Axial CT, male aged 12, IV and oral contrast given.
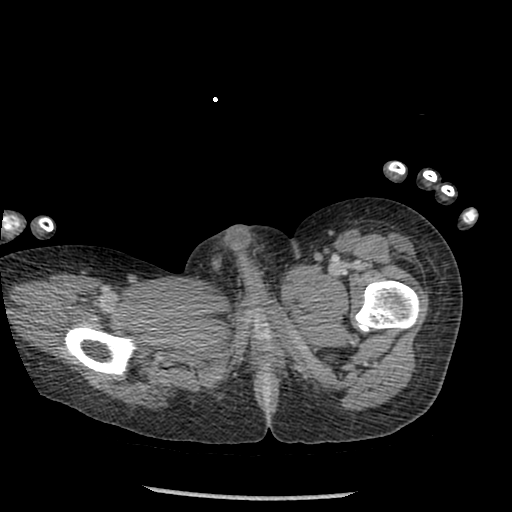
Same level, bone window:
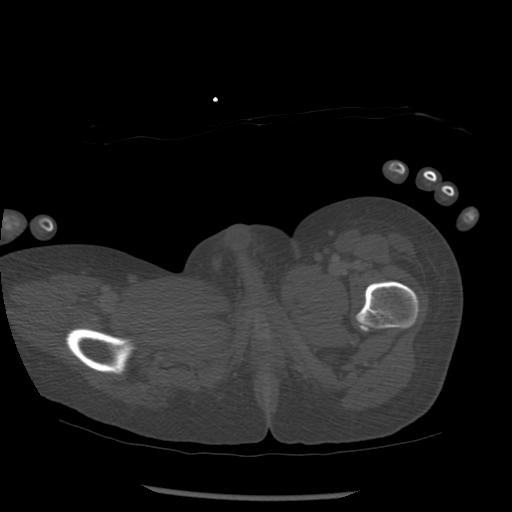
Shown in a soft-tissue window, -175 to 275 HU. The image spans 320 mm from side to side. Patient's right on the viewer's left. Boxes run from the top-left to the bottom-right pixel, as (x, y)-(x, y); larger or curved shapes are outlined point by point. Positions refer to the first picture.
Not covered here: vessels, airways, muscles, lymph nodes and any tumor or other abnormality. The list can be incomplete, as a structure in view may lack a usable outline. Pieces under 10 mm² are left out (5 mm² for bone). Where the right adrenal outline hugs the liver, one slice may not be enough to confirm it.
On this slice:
Right proximal femur at outline (79, 327) (90, 328) (133, 341) (133, 347) (121, 373) (115, 374) (96, 371) (82, 362) (69, 349) (66, 343) (66, 336) (70, 330); 8.7 cm². Left proximal femur at outline (392, 280) (406, 284) (414, 291) (418, 301) (414, 322) (407, 328) (384, 327) (367, 331) (361, 329) (357, 324) (356, 314) (365, 302) (365, 288) (371, 283); 9.9 cm². Other bones: (4, 215)-(18, 230); (39, 219)-(52, 231); (389, 165)-(404, 173); (424, 171)-(436, 181); (441, 185)-(452, 195); (464, 213)-(472, 222). Skin surface at outline (362, 197) (394, 200) (425, 218) (449, 246) (461, 281) (461, 318) (441, 388) (431, 405) (399, 430) (376, 439) (328, 444) (292, 444) (273, 437) (242, 444) (164, 441) (88, 417) (44, 395) (32, 379) (14, 339) (1, 298) (0, 256) (1, 250) (27, 247) (34, 239) (25, 233) (9, 243) (1, 243) (1, 217) (4, 215) (16, 213) (29, 219) (43, 217) (51, 222) (53, 237) (60, 243) (110, 248) (175, 271) (185, 264) (202, 242) (231, 226) (263, 225) (291, 231) (326, 206); outline (393, 163) (397, 163) (405, 169) (406, 175) (404, 177) (400, 179) (393, 179) (388, 175) (387, 168) (389, 165); outline (424, 171) (435, 172) (452, 187) (454, 196) (450, 201) (441, 201) (420, 185) (417, 180) (417, 176) (418, 174); (462, 212)-(472, 223).